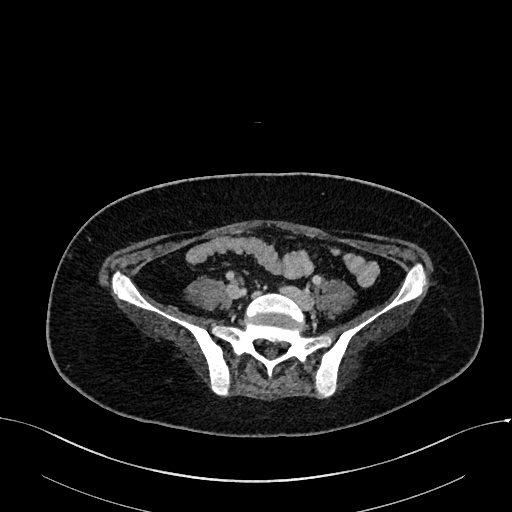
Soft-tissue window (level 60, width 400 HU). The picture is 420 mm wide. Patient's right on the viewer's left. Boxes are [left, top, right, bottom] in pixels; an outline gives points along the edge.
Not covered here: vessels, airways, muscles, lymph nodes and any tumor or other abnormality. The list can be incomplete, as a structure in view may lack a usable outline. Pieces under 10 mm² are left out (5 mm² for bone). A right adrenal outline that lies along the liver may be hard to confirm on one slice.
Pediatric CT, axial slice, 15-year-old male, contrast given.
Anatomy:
[{"structure": "large intestine", "location": ["outline 246,236 257,237 273,246 280,258 293,250 300,249 307,252 310,260 315,265 313,272 304,278 288,279 281,274 269,272 255,255 249,253 240,254 232,250 226,253 215,253 203,262 192,265 186,259 187,251 190,248 212,238", "[312, 253, 318, 259]", "outline 330,247 356,254 369,261 375,260 380,267 380,273 375,282 371,286 366,288 360,286 343,259 330,252 328,249"], "area": "about 24.9 cm² on this slice"},
{"structure": "skeleton", "location": ["outline 117,272 121,276 127,278 138,293 150,305 164,314 202,328 207,332 212,341 221,349 222,357 227,367 228,383 226,385 226,393 217,393 212,388 213,385 206,357 192,332 182,324 157,311 141,307 120,298 113,287 113,278", "outline 249,323 289,330 296,329 302,338 325,337 330,339 330,343 309,353 303,361 294,355 283,359 274,365 270,375 262,361 245,351 237,354 229,341 216,335 212,331 214,327 218,326 228,329 235,328 244,332 with a hole 262,337 271,340 276,338 285,340 290,342 291,346 281,357 274,360 267,360 255,351 252,344 254,339", "outline 269,294 276,294 290,299 299,308 303,316 302,320 300,322 297,321 287,313 276,311 261,311 257,312 252,316 249,316 247,314 247,310 250,304 256,298", "outline 418,265 421,266 424,276 421,292 415,297 378,314 351,336 337,367 334,389 330,394 325,395 319,390 316,382 316,375 321,365 322,357 334,346 345,331 358,326 389,305 397,297 409,272"]},
{"structure": "outer skin contour", "location": ["outline 249,172 317,172 346,176 402,192 440,214 465,243 479,277 483,332 471,363 444,385 376,419 345,429 296,437 228,437 144,423 103,409 69,385 54,366 48,350 46,315 52,282 62,255 84,223 108,204 133,192 179,180"]}]